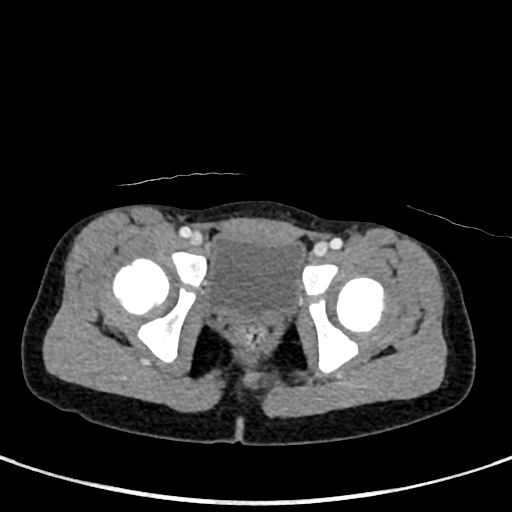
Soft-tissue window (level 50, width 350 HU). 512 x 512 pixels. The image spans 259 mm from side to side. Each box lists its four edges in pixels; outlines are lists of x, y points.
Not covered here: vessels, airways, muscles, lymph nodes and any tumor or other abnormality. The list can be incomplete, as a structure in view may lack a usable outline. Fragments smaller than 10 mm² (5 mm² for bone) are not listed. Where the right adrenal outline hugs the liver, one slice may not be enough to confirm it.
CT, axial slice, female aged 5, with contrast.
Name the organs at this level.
Bladder, rectum, head of the right femur and head of the left femur.
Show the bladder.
Outline (216, 234) (268, 242) (302, 241) (306, 255) (296, 308) (279, 316) (207, 311) (205, 298) (212, 242).
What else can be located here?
Rectum: outline (229, 325) (262, 326) (267, 328) (267, 338) (260, 350) (252, 359) (248, 360) (243, 357) (234, 340) (228, 332)
Head of the right femur: outline (136, 258) (146, 258) (155, 262) (163, 270) (169, 282) (169, 291) (165, 299) (159, 305) (141, 315) (135, 315) (125, 310) (114, 296) (112, 290) (112, 281) (116, 273)
Head of the left femur: outline (356, 277) (371, 278) (378, 282) (383, 288) (383, 303) (379, 321) (370, 331) (366, 332) (357, 332) (346, 328) (338, 320) (336, 315) (336, 303) (340, 290) (345, 283)
Remaining bones: outline (181, 290) (191, 292) (194, 295) (194, 299) (181, 324) (176, 354) (170, 361) (165, 361) (158, 357) (144, 343) (138, 333) (145, 324) (166, 316) (175, 307); outline (177, 252) (184, 252) (188, 254) (201, 256) (204, 258) (205, 273) (197, 285) (186, 283) (181, 279) (173, 260) (173, 255); outline (325, 264) (334, 266) (336, 268) (336, 271) (329, 284) (323, 291) (317, 294) (310, 294) (306, 290) (304, 285) (304, 270) (308, 266) (320, 266); outline (321, 301) (325, 305) (325, 314) (328, 321) (357, 347) (357, 352) (352, 357) (330, 371) (324, 371) (320, 367) (318, 334) (310, 312) (310, 307)
Body surface (skin): outline (249, 200) (278, 202) (326, 218) (380, 224) (417, 238) (439, 253) (459, 282) (475, 342) (473, 381) (462, 401) (437, 417) (368, 439) (312, 447) (255, 449) (230, 444) (186, 445) (121, 433) (53, 407) (30, 390) (21, 364) (22, 332) (48, 259) (67, 230) (91, 214) (130, 204) (205, 208)